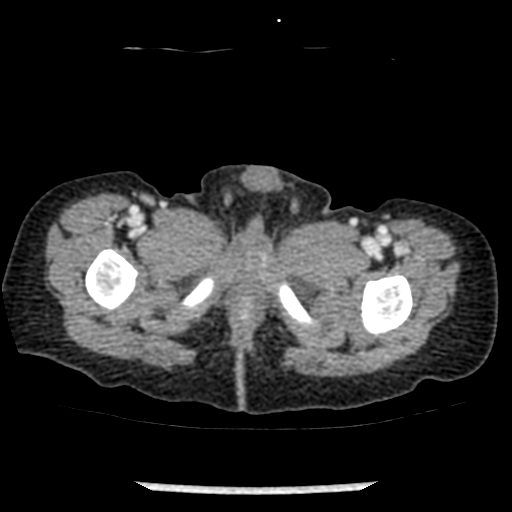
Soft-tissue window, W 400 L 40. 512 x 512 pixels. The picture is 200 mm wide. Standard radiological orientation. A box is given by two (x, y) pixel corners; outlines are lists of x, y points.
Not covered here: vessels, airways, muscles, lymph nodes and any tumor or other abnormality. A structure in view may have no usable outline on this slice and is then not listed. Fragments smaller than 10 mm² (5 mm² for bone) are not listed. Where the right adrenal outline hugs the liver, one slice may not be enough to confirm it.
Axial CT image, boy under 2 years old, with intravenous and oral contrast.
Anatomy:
Upper right femur: (85, 249)-(137, 308)
Rectum: (236, 294)-(254, 318)
Upper left femur: (362, 276)-(411, 332)
Remaining bones: (183, 278)-(212, 306); (279, 285)-(310, 323)
Body surface (skin): outline (233, 164) (259, 164) (286, 170) (313, 182) (337, 201) (351, 206) (366, 207) (394, 199) (412, 199) (446, 208) (469, 220) (491, 248) (498, 281) (496, 330) (483, 362) (463, 377) (427, 383) (398, 397) (364, 407) (258, 416) (164, 401) (132, 390) (102, 385) (21, 347) (1, 306) (1, 302) (5, 302) (1, 267) (24, 217) (40, 197) (64, 182) (107, 172) (132, 173) (163, 190) (181, 191) (192, 187) (212, 171)